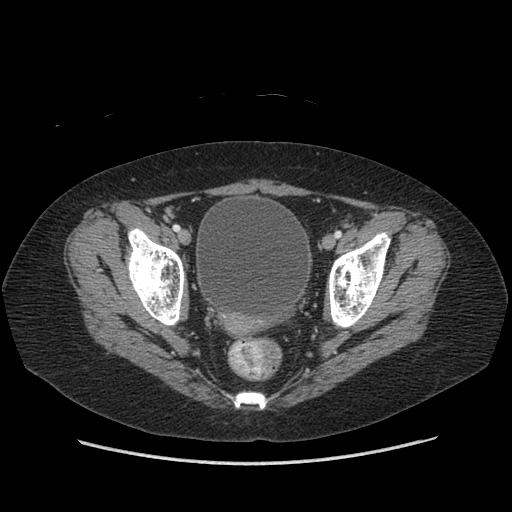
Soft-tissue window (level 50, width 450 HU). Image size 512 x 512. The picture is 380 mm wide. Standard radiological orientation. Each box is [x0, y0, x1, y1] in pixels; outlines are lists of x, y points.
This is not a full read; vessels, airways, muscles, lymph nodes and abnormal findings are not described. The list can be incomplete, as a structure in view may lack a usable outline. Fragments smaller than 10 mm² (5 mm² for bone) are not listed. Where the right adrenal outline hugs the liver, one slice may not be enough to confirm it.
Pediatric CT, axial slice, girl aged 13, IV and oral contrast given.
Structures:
[{"structure": "urinary bladder", "location": ["outline 240,196 267,198 284,206 300,224 309,246 310,268 305,285 297,299 276,314 220,309 208,301 199,284 197,242 202,221 217,203"]},
{"structure": "rectum", "location": ["[228, 335, 281, 381]"]},
{"structure": "bones", "location": ["outline 136,228 154,243 173,251 181,262 184,279 179,316 170,325 154,317 145,308 130,278 128,266 133,249 129,234", "[234, 393, 265, 408]", "outline 382,233 385,233 389,243 375,294 359,318 348,326 339,325 332,318 329,299 329,276 334,262"]},
{"structure": "skin surface", "location": ["outline 232,140 295,142 355,154 420,181 454,205 488,245 507,289 499,332 485,365 470,377 382,421 328,437 290,443 197,441 146,433 79,405 33,373 18,349 1,285 14,255 40,215 69,189 109,168 167,150"]}]